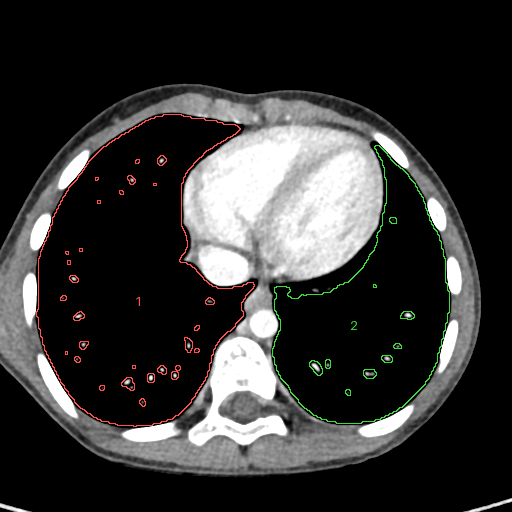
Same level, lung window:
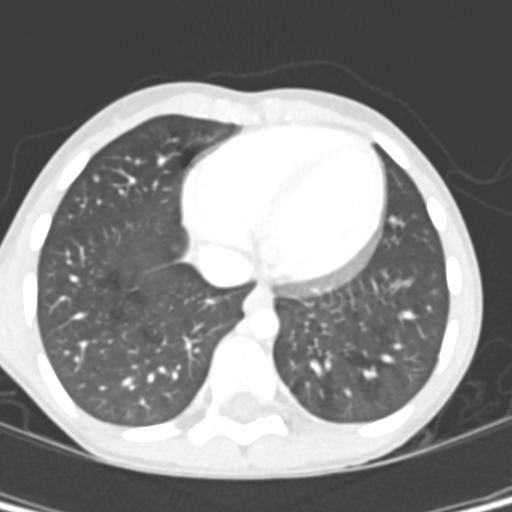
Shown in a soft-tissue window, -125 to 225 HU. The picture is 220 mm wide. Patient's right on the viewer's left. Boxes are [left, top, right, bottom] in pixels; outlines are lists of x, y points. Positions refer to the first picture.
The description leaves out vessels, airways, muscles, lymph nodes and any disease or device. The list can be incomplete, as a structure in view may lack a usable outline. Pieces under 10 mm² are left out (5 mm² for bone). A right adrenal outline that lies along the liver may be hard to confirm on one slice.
Axial CT, boy aged 6, with contrast.
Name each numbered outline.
1: right lung
2: left lung
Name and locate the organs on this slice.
Right lung: outline 163,114 216,120 240,128 207,150 183,178 181,225 187,247 179,260 190,264 218,288 241,286 247,282 253,282 254,286 241,303 243,316 215,346 207,376 191,402 178,415 160,423 117,425 93,417 74,402 44,350 36,316 38,258 62,197 88,161 121,134
Heart: outline 286,125 330,128 361,139 377,161 382,195 371,231 345,261 309,277 276,280 204,246 189,225 185,196 192,173 223,145 253,130
Spinal canal: outline 238,392 248,392 252,394 259,403 258,414 253,419 246,422 235,420 229,415 227,411 228,400 233,394
Esophagus: [245, 287, 268, 309]
Left lung: outline 375,145 379,145 408,174 423,197 443,249 449,312 437,362 425,384 402,407 374,421 336,423 321,419 304,408 276,370 272,348 280,320 274,310 274,287 289,287 287,294 292,298 301,294 321,294 347,282 363,266 376,244 386,202 384,168
Bones: outline 28,274 32,274 34,276 36,284 35,310 30,323 28,323 26,320 23,303 23,283; [30, 214, 50, 249]; outline 40,354 45,358 59,384 70,399 76,413 75,417 70,415 62,408 46,385 38,365 38,356; [58, 151, 88, 188]; outline 167,423 171,423 173,425 172,428 175,433 163,439 153,441 134,441 128,439 123,435 128,430 156,426; outline 237,337 255,342 268,360 275,377 273,395 267,399 248,389 233,391 217,407 218,414 242,425 275,415 281,419 286,432 265,433 247,444 238,443 224,434 216,434 198,445 190,440 189,432 207,416 211,407 213,393 210,380 217,352 222,344; outline 408,406 412,407 410,414 398,427 390,432 377,436 365,436 359,431 362,427 383,420; [375, 133, 408, 167]; [428, 198, 446, 230]; [439, 320, 457, 371]; [447, 257, 461, 293]
Skin surface: outline 171,84 202,84 241,92 306,90 350,100 372,110 396,128 424,158 447,190 465,228 477,267 480,288 477,338 463,373 443,403 393,449 349,467 309,475 206,477 135,469 111,463 89,451 1,370 1,236 12,224 43,170 84,125 130,95